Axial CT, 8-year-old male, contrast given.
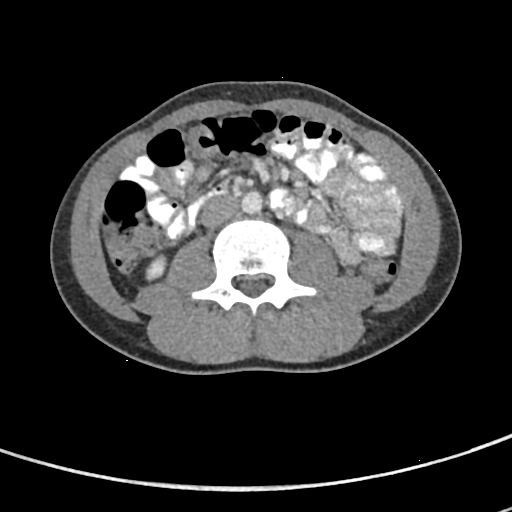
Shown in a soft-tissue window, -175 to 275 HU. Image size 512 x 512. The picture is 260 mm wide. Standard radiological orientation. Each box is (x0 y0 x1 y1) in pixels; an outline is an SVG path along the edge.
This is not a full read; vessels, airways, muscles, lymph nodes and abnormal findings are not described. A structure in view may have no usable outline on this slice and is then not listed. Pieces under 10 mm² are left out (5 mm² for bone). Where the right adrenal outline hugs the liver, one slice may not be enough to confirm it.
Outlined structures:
Small intestine: outline M140 154L160 170L177 168L188 159L197 163L208 162L212 172L198 187L195 193L197 196L229 175L235 174L231 190L229 193L210 197L197 215L194 231L177 241L168 237L165 224L149 213L146 188L131 177H119Z; (231 156 251 170); outline M286 113L330 123L357 150L371 154L384 168L404 206L403 222L393 254L372 255L354 266L349 265L339 258L326 235L288 222L281 210L268 208L265 197L275 186L270 184L271 169L262 160L270 153L268 140L278 129L280 116Z with a hole M275 154L291 163L338 205L344 218L340 225L333 223L312 199L301 198L276 185Z. Large intestine: outline M124 179L136 182L145 190L147 213L163 225L165 235L175 242L170 248L144 256L126 274L120 272L110 258L100 225L102 205L110 186L115 181Z; outline M255 109L271 110L277 116V126L266 141L268 151L263 157L241 154L229 160L210 158L198 161L189 156L173 167L162 168L153 163L146 153V142L164 129H186L209 116H230Z; outline M374 257L388 258L394 260L398 267L397 276L387 283H381L362 276L359 272L360 265L364 261Z. The right kidney is at outline M160 253H163L167 259L164 274L157 279L150 281L146 280L144 276L145 269L150 262Z. Skeleton at outline M243 220H260L281 231L289 247L287 274L293 282L313 288L316 291L313 295L290 297L279 308L271 302H262L254 313L247 303L237 301L225 309L215 300L192 297L193 292L210 286L216 278L213 255L216 238L226 226Z with a hole M259 272L272 274L275 283L256 298H249L230 283L234 275Z. Outer skin contour at outline M225 81H291L326 90L396 131L434 169L457 214L461 233L460 262L453 285L442 304L408 337L368 359L328 371L184 374L147 365L116 351L87 331L69 311L54 281L50 241L59 205L78 170L109 138L168 99L196 86Z.